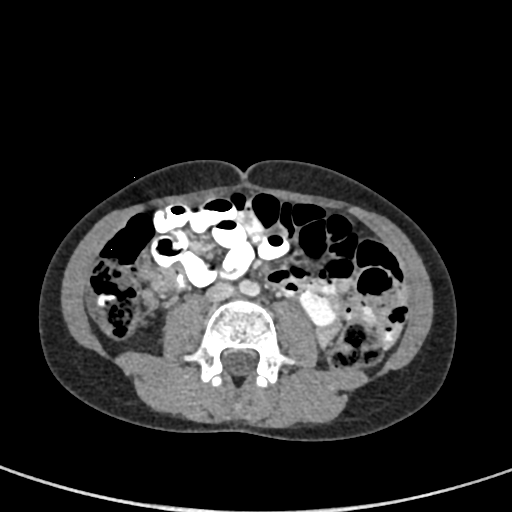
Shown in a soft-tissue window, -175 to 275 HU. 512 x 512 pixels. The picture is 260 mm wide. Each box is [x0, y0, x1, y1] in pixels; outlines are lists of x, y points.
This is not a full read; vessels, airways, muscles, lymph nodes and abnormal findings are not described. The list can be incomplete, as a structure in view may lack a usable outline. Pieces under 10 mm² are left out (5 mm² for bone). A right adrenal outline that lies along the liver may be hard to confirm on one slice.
Pediatric CT, axial slice, female aged 6, with contrast.
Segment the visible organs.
The large intestine is at outline 151,207 155,208 152,218 155,235 150,253 160,267 171,273 175,289 169,294 158,293 149,283 143,282 137,324 123,336 113,337 97,326 86,309 83,299 86,274 99,247 115,227 133,212; [328, 319, 384, 368]. The small intestine is at outline 234,191 246,195 267,191 292,201 316,204 348,217 359,235 386,243 401,262 409,288 407,320 392,348 386,351 369,323 364,318 355,317 344,323 326,350 321,350 314,328 300,303 264,281 270,270 303,259 296,248 275,260 256,255 246,273 235,281 217,281 200,290 178,292 172,272 157,263 151,252 157,235 156,211 163,206 176,203 191,205 204,198. The skeleton is at outline 238,300 256,304 270,315 279,353 293,361 283,364 277,371 276,380 273,383 268,381 265,386 259,386 256,382 260,360 256,349 224,348 219,355 222,370 217,375 221,381 216,386 210,379 206,382 202,380 202,367 196,361 185,358 199,348 213,313 221,306. Outer skin contour: outline 192,160 219,160 236,165 293,160 323,166 373,190 423,231 449,275 455,298 456,329 453,354 445,378 421,408 373,433 328,441 295,441 238,432 189,433 144,427 95,409 59,382 44,356 38,318 42,284 54,253 73,226 103,200 151,172.